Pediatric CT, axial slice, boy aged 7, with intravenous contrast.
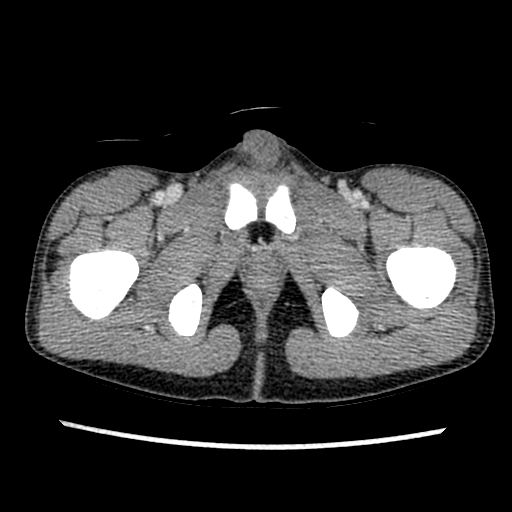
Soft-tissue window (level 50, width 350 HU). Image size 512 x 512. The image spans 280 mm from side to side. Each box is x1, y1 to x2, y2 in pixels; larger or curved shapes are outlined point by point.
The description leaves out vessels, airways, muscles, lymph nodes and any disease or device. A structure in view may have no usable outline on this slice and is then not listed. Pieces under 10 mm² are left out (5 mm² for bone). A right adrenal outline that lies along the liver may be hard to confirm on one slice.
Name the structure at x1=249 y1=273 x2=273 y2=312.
Rectum.
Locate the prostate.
At x1=248 y1=248 x2=275 y2=268.
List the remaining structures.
Right proximal femur: outline [100, 252, 129, 254, 137, 265, 137, 275, 115, 307, 108, 314, 95, 318, 85, 314, 71, 297, 71, 266, 82, 255]
Left proximal femur: outline [408, 248, 437, 249, 446, 254, 453, 264, 454, 278, 451, 288, 441, 301, 432, 306, 413, 305, 394, 288, 388, 272, 388, 260, 394, 252]
Other bones: x1=168 y1=284 x2=202 y2=336; x1=225 y1=183 x2=257 y2=229; x1=266 y1=186 x2=296 y2=233; x1=321 y1=287 x2=358 y2=337
Skin surface: outline [254, 130, 275, 134, 326, 168, 346, 170, 381, 163, 412, 164, 442, 174, 463, 191, 477, 213, 485, 236, 494, 300, 491, 340, 475, 362, 454, 373, 381, 395, 336, 403, 290, 405, 186, 401, 152, 395, 68, 369, 42, 357, 31, 347, 25, 331, 25, 309, 36, 244, 48, 211, 69, 184, 88, 172, 115, 165, 193, 170]